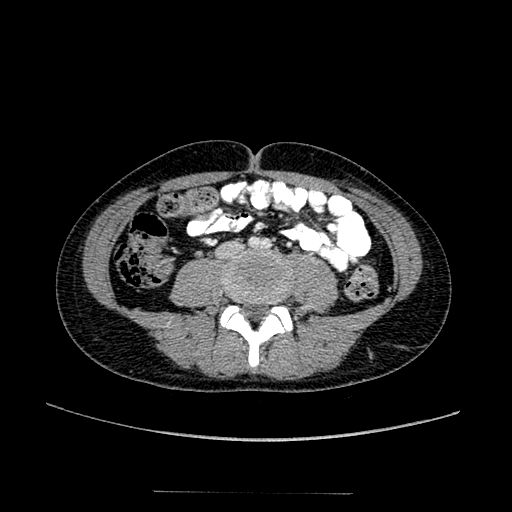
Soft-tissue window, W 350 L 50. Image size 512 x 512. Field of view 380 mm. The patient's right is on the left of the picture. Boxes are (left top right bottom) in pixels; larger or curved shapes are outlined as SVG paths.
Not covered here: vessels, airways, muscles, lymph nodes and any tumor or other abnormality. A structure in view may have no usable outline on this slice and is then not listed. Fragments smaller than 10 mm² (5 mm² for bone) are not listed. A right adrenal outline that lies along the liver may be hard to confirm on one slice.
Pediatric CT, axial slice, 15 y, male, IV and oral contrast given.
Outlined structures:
| Organ or tissue | Where |
|---|---|
| Large intestine | outline M203 186H215L220 197L208 218L198 220L172 216L165 219L170 229L165 252L174 259L168 280L143 291L132 289L119 276L113 262V249L126 235L132 215L140 210L155 208L158 205L157 198L165 191L183 192Z; (343 264 378 300) |
| Small intestine | outline M259 180L283 182L323 192L328 197L334 194L351 200L371 238L367 255L339 273L317 254L302 250L294 241L281 236L278 233L281 228L298 222L324 230L326 223L332 221L326 213L315 212L307 203L291 213L257 209L253 213V222L241 233L187 234L190 220L207 222L223 203V185L243 181L252 184Z |
| Bones | outline M229 306H236L238 308L237 312L243 316L250 328L255 332L259 330L265 319L272 313V308L276 306L284 307L287 309L291 320V329L285 330L283 333H275L265 341L261 342L258 346V362L256 365L252 366L248 361V341L238 331L227 328L220 322L221 315Z |
| Skin surface | outline M207 140L237 142L254 150L279 142L317 146L369 171L414 208L437 237L447 260L451 282L447 315L427 348L402 367L380 377L346 387L301 392L208 393L163 389L112 373L87 356L66 330L56 299L58 260L70 231L101 194L136 168L180 146Z |